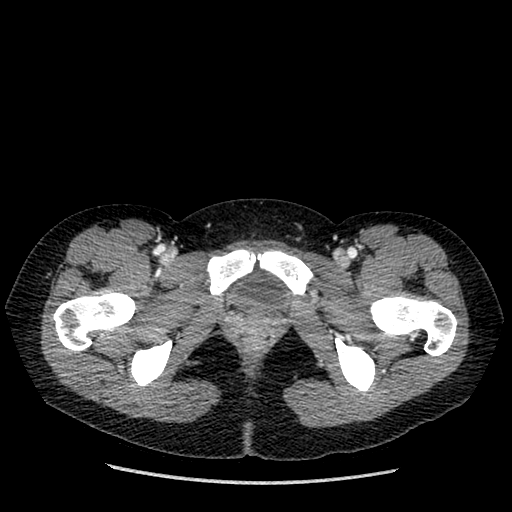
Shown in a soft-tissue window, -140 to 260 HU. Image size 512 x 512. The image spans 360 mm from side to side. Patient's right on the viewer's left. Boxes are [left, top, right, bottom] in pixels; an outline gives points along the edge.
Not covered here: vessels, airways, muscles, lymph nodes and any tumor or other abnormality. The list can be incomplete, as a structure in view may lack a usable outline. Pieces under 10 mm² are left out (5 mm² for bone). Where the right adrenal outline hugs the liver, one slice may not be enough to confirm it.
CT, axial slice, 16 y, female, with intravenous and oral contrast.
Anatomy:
[{"structure": "urinary bladder", "location": ["outline 255,273 269,274 284,285 289,298 288,305 285,309 278,311 262,307 238,306 230,301 229,295 233,286 242,278"]},
{"structure": "rectum", "location": ["outline 250,335 262,338 265,343 262,352 254,361 250,361 246,358 242,348 242,339"]},
{"structure": "right proximal femur", "location": ["outline 107,294 122,294 133,301 133,313 129,319 119,325 99,328 89,327 86,330 86,336 91,341 88,346 78,350 66,347 56,330 54,321 56,310 63,304 77,298"]},
{"structure": "left proximal femur", "location": ["outline 387,297 400,297 423,303 434,302 448,309 456,324 450,344 437,355 431,355 424,349 428,340 426,329 415,328 400,334 381,329 372,317 371,307 378,300"]},
{"structure": "other bones", "location": ["[111, 326, 115, 330]", "outline 167,341 171,342 171,349 164,369 156,378 148,384 138,385 132,377 130,370 132,359 135,353 139,350 146,350 154,346 161,345", "outline 235,250 246,250 255,255 276,250 298,258 311,272 304,292 302,294 293,293 282,279 261,267 256,260 249,272 236,278 220,294 212,294 210,292 211,282 208,271 210,259", "outline 338,336 342,337 342,340 346,345 360,348 373,361 375,373 371,386 368,390 359,391 344,377 340,367 335,344 335,340"]},
{"structure": "skin surface", "location": ["outline 244,198 293,202 332,220 367,212 407,212 435,220 453,231 482,265 501,309 501,325 495,344 468,397 438,419 383,445 307,461 269,461 252,457 197,459 161,453 103,433 51,406 24,363 7,309 12,286 36,243 65,218 95,206 136,204 181,218 212,204"]}]